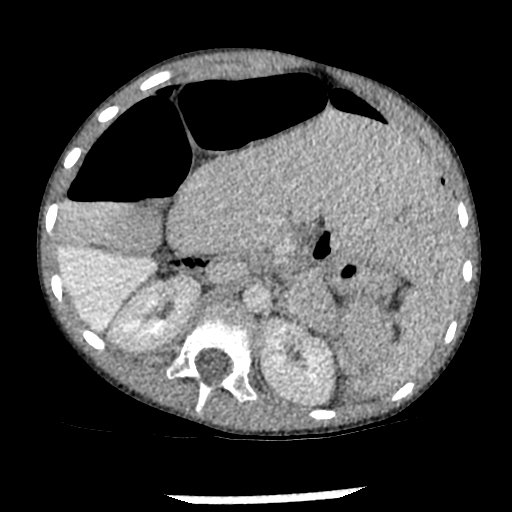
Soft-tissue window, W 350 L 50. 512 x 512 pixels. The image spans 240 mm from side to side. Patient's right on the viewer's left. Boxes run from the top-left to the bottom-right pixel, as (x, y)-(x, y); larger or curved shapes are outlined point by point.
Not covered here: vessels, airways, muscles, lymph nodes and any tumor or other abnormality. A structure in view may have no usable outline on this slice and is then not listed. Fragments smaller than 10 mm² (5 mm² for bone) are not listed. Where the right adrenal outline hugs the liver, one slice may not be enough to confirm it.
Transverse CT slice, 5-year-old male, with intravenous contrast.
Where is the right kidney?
Outline (177, 275) (186, 275) (196, 280) (200, 294) (189, 317) (176, 335) (168, 342) (146, 350) (126, 350) (111, 343) (108, 330) (129, 299) (147, 283) (153, 280) (167, 280).
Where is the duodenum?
Outline (224, 253) (241, 253) (243, 254) (243, 256) (239, 258) (219, 261) (201, 271) (178, 270) (168, 267) (164, 262) (167, 258) (170, 257).
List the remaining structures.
- Large bowel: outline (288, 71) (310, 72) (319, 76) (328, 89) (328, 105) (309, 119) (275, 135) (232, 151) (199, 155) (163, 211) (162, 238) (154, 255) (155, 271) (132, 291) (103, 331) (89, 328) (77, 313) (60, 271) (58, 215) (66, 186) (94, 139) (120, 113) (160, 86) (190, 79); outline (353, 298) (367, 298) (378, 302) (386, 311) (394, 332) (389, 353) (363, 369) (352, 359) (345, 342) (339, 334) (339, 319) (342, 308) (347, 300)
- Liver: outline (330, 111) (381, 124) (412, 140) (429, 159) (440, 186) (453, 203) (461, 242) (461, 277) (455, 307) (439, 339) (422, 289) (395, 267) (333, 253) (333, 230) (321, 217) (311, 220) (298, 235) (262, 249) (183, 252) (168, 241) (166, 227) (171, 207) (196, 169) (284, 134); (283, 251)-(301, 268)
- Vertebral canal: (195, 348)-(230, 380)
- Left kidney: outline (271, 317) (280, 317) (301, 326) (310, 335) (324, 340) (329, 347) (335, 366) (336, 384) (327, 402) (308, 405) (292, 401) (276, 392) (266, 380) (260, 364) (260, 346) (266, 323)
- Pancreas: (288, 270)-(336, 336); (334, 341)-(359, 374)
- Stomach: (332, 258)-(398, 296)
- Spleen: outline (410, 288) (418, 289) (429, 307) (434, 327) (431, 354) (420, 368) (395, 388) (362, 401) (345, 402) (348, 379) (353, 375) (362, 374) (373, 365) (390, 357) (394, 345) (400, 338) (400, 309) (404, 296)
- Bone: (46, 205)-(57, 229); (52, 276)-(61, 297); (64, 149)-(79, 167); (84, 332)-(103, 348); (99, 107)-(117, 121); (142, 72)-(168, 89); outline (216, 322) (230, 329) (240, 330) (245, 335) (249, 352) (249, 368) (246, 377) (254, 394) (252, 399) (240, 399) (223, 385) (224, 380) (232, 372) (234, 363) (231, 357) (217, 346) (204, 347) (195, 355) (194, 363) (197, 371) (195, 375) (184, 375) (174, 379) (167, 379) (162, 375) (162, 371) (179, 356) (187, 338) (197, 328) (206, 323); (198, 386)-(208, 408); (312, 410)-(333, 419); (394, 383)-(412, 399); (446, 324)-(455, 341); (458, 205)-(467, 225); (463, 263)-(471, 279)
- Body surface (skin): outline (231, 47) (276, 50) (375, 80) (422, 109) (446, 135) (461, 162) (473, 198) (481, 248) (475, 306) (465, 334) (441, 374) (415, 401) (389, 418) (313, 437) (266, 439) (219, 431) (152, 407) (107, 382) (72, 349) (48, 310) (36, 258) (38, 216) (50, 176) (70, 140) (108, 97) (145, 70) (187, 52)